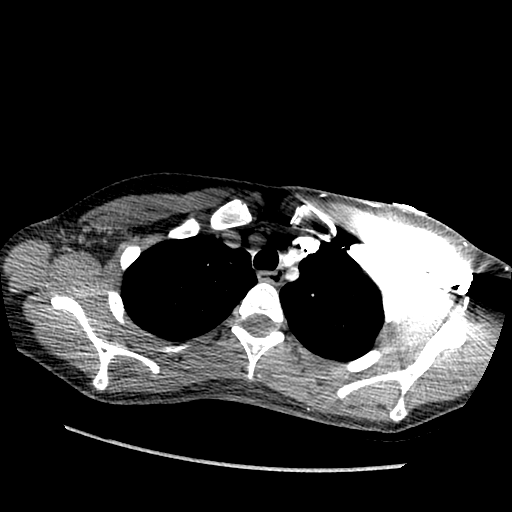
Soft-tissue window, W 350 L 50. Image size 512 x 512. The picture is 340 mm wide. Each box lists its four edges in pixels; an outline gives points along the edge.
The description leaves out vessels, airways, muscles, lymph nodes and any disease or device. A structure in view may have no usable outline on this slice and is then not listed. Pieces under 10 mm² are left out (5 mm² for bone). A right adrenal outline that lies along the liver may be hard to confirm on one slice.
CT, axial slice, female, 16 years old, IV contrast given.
On this slice:
Right lung: outline (198, 235) (213, 236) (230, 248) (244, 249) (249, 254) (249, 263) (257, 280) (227, 317) (210, 330) (181, 340) (160, 337) (139, 326) (126, 311) (121, 295) (123, 276) (152, 246) (165, 240) (183, 240). Spinal canal: outline (255, 313) (261, 313) (266, 315) (271, 320) (272, 323) (272, 328) (270, 332) (262, 337) (256, 337) (250, 334) (245, 326) (246, 319) (250, 315). The esophagus is at outline (278, 268) (282, 268) (283, 270) (283, 279) (278, 285) (259, 279) (259, 271) (270, 272) (275, 271). The left lung is at outline (339, 234) (350, 239) (345, 252) (354, 262) (345, 270) (353, 272) (365, 285) (365, 292) (378, 300) (381, 311) (381, 324) (369, 348) (352, 359) (325, 357) (309, 349) (290, 328) (280, 300) (280, 291) (300, 277) (300, 263). Skeleton at outline (56, 295) (66, 296) (74, 300) (80, 306) (84, 315) (88, 319) (87, 321) (94, 334) (102, 341) (110, 345) (116, 345) (152, 361) (158, 367) (158, 371) (154, 373) (148, 365) (135, 357) (125, 354) (115, 354) (107, 364) (107, 384) (103, 389) (96, 388) (93, 381) (100, 368) (100, 357) (98, 355) (98, 351) (78, 319) (71, 312) (56, 309) (52, 305) (51, 299); outline (110, 291) (115, 292) (121, 299) (123, 307) (123, 322) (120, 322) (110, 309) (108, 301) (108, 292); outline (134, 246) (138, 247) (140, 252) (132, 262) (125, 268) (123, 268) (120, 262) (121, 256) (126, 248); left=166, top=346, right=183, bottom=351; outline (191, 219) (193, 219) (198, 225) (198, 230) (194, 235) (181, 238) (171, 237) (169, 235) (172, 230) (181, 226); outline (234, 200) (239, 200) (242, 205) (245, 204) (251, 216) (251, 219) (240, 225) (235, 225) (223, 229) (215, 229) (211, 225) (212, 216) (222, 206); outline (235, 325) (245, 330) (255, 338) (265, 337) (269, 335) (272, 331) (278, 331) (282, 333) (284, 337) (282, 341) (268, 348) (258, 358) (255, 363) (251, 377) (248, 377) (249, 360) (245, 348) (232, 331) (232, 327); outline (261, 283) (266, 283) (270, 285) (277, 294) (279, 307) (283, 318) (280, 322) (275, 322) (264, 313) (254, 312) (243, 318) (239, 312) (239, 308) (247, 294) (254, 287); outline (308, 204) (322, 212) (333, 223) (335, 227) (335, 234) (330, 240) (320, 238) (316, 235) (311, 236) (307, 233) (302, 233) (291, 228) (291, 221) (296, 212) (296, 209) (302, 206) (307, 206); outline (452, 323) (461, 326) (467, 333) (465, 341) (460, 342) (454, 347) (447, 345) (442, 348) (433, 358) (430, 366) (403, 394) (401, 385) (397, 380) (380, 380) (352, 390) (342, 398) (338, 396) (338, 390) (345, 385) (389, 372) (404, 370) (416, 360) (417, 355) (423, 349) (426, 342) (430, 340) (442, 326); outline (373, 350) (377, 351) (380, 355) (377, 361) (365, 369) (359, 371) (350, 371) (347, 368) (348, 364); outline (386, 296) (389, 296) (395, 300) (395, 313) (393, 317) (389, 320) (386, 316) (386, 311) (384, 308) (384, 298); outline (401, 398) (403, 399) (406, 414) (401, 419) (395, 421) (390, 417) (390, 412) (397, 405) (398, 401). Outer skin contour: outline (158, 172) (215, 176) (272, 186) (300, 186) (403, 204) (428, 214) (505, 263) (510, 268) (507, 275) (480, 275) (471, 283) (471, 291) (481, 299) (497, 303) (503, 317) (489, 360) (468, 397) (445, 415) (407, 431) (386, 435) (331, 427) (256, 405) (221, 399) (150, 406) (111, 405) (82, 395) (47, 371) (25, 355) (14, 338) (1, 296) (1, 244) (22, 228) (62, 212) (105, 186).